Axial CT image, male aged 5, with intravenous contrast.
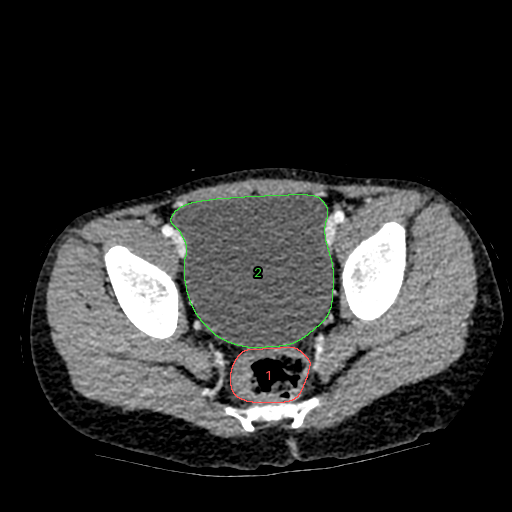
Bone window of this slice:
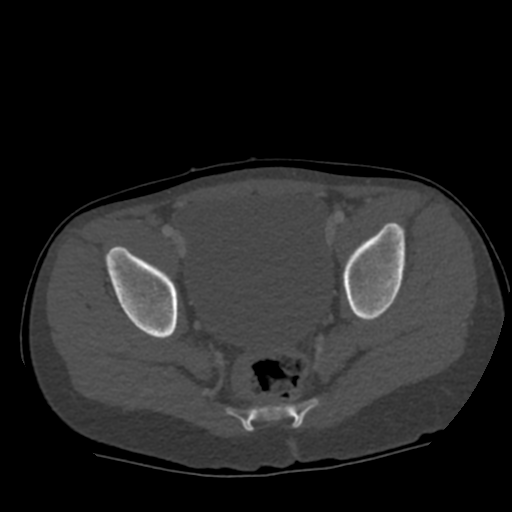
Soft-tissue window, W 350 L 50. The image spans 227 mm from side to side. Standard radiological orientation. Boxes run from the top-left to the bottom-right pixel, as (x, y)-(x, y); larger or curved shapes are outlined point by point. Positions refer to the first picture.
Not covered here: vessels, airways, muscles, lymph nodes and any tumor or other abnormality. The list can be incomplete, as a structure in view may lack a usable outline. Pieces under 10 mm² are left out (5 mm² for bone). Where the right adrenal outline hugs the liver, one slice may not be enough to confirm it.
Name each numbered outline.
1: rectum
2: urinary bladder
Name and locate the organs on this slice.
The urinary bladder is at outline (288, 194) (317, 196) (327, 207) (324, 233) (333, 268) (329, 312) (312, 331) (290, 344) (247, 347) (228, 342) (215, 335) (200, 320) (190, 303) (184, 280) (186, 245) (170, 218) (175, 210) (191, 202). Rectum at outline (280, 347) (297, 348) (310, 362) (307, 377) (298, 396) (284, 402) (252, 402) (237, 397) (230, 385) (230, 372) (237, 356) (247, 349). Bones: outline (116, 245) (126, 248) (157, 267) (173, 282) (177, 291) (178, 316) (176, 327) (168, 337) (156, 338) (148, 335) (129, 319) (121, 307) (105, 261) (107, 252); outline (313, 398) (317, 399) (318, 404) (311, 408) (305, 414) (301, 424) (297, 427) (292, 426) (294, 418) (291, 416) (286, 416) (283, 414) (278, 419) (265, 419) (260, 415) (250, 422) (253, 429) (251, 431) (248, 431) (244, 428) (237, 417) (226, 413) (226, 408) (231, 408) (238, 415) (243, 418) (246, 418) (247, 414) (245, 411) (254, 407) (260, 408) (264, 406) (278, 406) (281, 404) (293, 404) (296, 406); outline (388, 222) (395, 222) (404, 230) (405, 265) (401, 285) (395, 299) (383, 313) (372, 320) (364, 320) (358, 317) (348, 304) (342, 274) (350, 254). Skin surface at outline (258, 167) (288, 167) (410, 180) (437, 190) (463, 211) (491, 259) (501, 293) (502, 311) (488, 360) (461, 406) (439, 428) (394, 448) (352, 458) (252, 470) (181, 465) (102, 443) (71, 427) (44, 395) (28, 344) (34, 288) (56, 237) (75, 218) (100, 206) (203, 176).